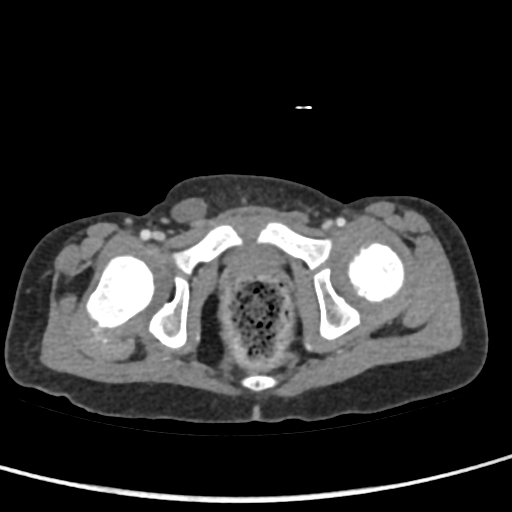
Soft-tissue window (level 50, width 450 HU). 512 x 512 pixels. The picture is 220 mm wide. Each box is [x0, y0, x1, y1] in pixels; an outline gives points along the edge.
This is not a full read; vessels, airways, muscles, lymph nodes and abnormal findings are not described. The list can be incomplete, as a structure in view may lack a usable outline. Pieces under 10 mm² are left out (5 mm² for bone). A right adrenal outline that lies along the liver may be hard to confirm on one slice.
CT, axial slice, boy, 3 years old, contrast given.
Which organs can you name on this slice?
Urinary bladder, rectum, gonad (testis), right proximal femur and left proximal femur.
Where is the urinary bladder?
At [223, 247, 282, 265].
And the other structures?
- Rectum: outline 249,274 274,274 282,278 289,288 294,309 294,328 287,352 278,364 263,372 249,371 236,362 226,347 220,328 220,303 225,291 235,280
- Gonad (testis): [172, 199, 206, 221]
- Right proximal femur: outline 119,256 136,258 147,266 153,278 152,296 144,308 121,324 114,327 101,327 95,319 88,315 86,302 96,289 107,263
- Left proximal femur: outline 374,243 382,244 392,249 401,261 404,271 403,282 399,290 391,297 381,301 370,301 360,296 350,283 348,277 350,261 361,250
- Other bones: outline 177,278 181,278 186,282 189,294 185,320 186,337 185,342 179,347 170,347 162,343 150,331 150,322 165,304 174,299 176,295; outline 219,226 231,227 240,239 240,243 225,248 208,261 197,262 188,273 184,271 178,265 175,256 199,243 212,230; [244, 376, 274, 389]; outline 271,223 282,224 293,232 306,238 314,240 328,240 331,245 327,257 317,266 311,268 303,259 291,255 274,243 259,241 258,238 260,233; outline 325,269 329,270 329,281 335,293 359,315 359,322 356,325 332,339 324,337 320,332 320,304 314,284 315,275
- Skin surface: outline 218,174 261,175 290,180 339,199 410,196 442,210 455,223 467,243 481,289 487,350 477,374 458,389 385,411 312,422 246,424 195,424 103,416 26,387 10,375 1,361 1,339 24,265 47,234 80,218 145,210 186,180